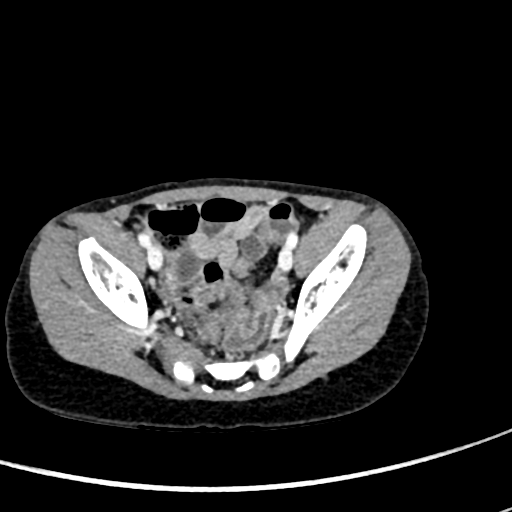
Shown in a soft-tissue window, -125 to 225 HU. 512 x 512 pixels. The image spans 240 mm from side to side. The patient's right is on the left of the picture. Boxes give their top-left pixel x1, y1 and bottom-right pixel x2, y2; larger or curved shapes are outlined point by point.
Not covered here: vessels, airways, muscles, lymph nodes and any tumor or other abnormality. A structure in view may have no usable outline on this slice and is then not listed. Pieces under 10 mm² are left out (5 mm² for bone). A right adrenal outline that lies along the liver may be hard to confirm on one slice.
Pediatric CT, axial slice, 5-year-old female, contrast given.
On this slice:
The large intestine is at outline [183, 204, 194, 204, 199, 207, 199, 225, 197, 229, 186, 238, 177, 252, 171, 255, 164, 255, 160, 251, 155, 237, 146, 228, 144, 216, 154, 209, 166, 209]; outline [208, 261, 218, 263, 234, 279, 251, 286, 263, 285, 281, 274, 288, 280, 288, 294, 283, 302, 275, 305, 270, 335, 261, 346, 232, 352, 213, 341, 191, 337, 183, 327, 178, 317, 180, 303, 196, 285]; outline [283, 202, 288, 203, 292, 207, 294, 216, 299, 222, 299, 229, 297, 231, 292, 229, 281, 245, 275, 243, 270, 245, 265, 255, 259, 260, 253, 261, 248, 259, 240, 252, 239, 246, 241, 241, 248, 237, 258, 227, 266, 212, 271, 207]. Small intestine: outline [211, 197, 232, 198, 248, 205, 266, 207, 255, 227, 237, 244, 240, 256, 251, 263, 251, 269, 247, 276, 237, 278, 217, 260, 207, 259, 201, 265, 194, 284, 172, 305, 165, 302, 160, 294, 160, 273, 165, 260, 179, 253, 188, 239, 199, 231, 202, 203]. The bones are at outline [87, 238, 94, 239, 138, 279, 147, 307, 145, 326, 137, 327, 122, 320, 98, 297, 89, 284, 78, 253, 80, 243]; x1=174 y1=362 x2=193 y2=381; outline [232, 362, 248, 362, 250, 365, 241, 375, 233, 379, 222, 379, 216, 377, 207, 369, 207, 367, 211, 364]; x1=240 y1=383 x2=251 y2=390; x1=256 y1=355 x2=279 y2=379; outline [355, 224, 365, 232, 365, 250, 359, 269, 333, 306, 308, 334, 297, 353, 289, 360, 286, 357, 285, 345, 294, 322, 302, 286, 348, 228]. The skin surface is at outline [206, 177, 277, 180, 351, 190, 383, 203, 402, 221, 421, 257, 429, 308, 421, 344, 399, 382, 378, 401, 345, 418, 285, 429, 185, 432, 134, 429, 70, 419, 33, 404, 22, 393, 10, 371, 2, 340, 1, 315, 23, 255, 35, 234, 51, 218, 78, 204, 157, 183].